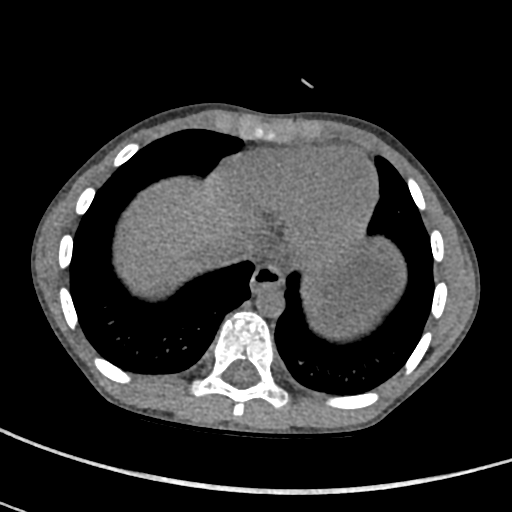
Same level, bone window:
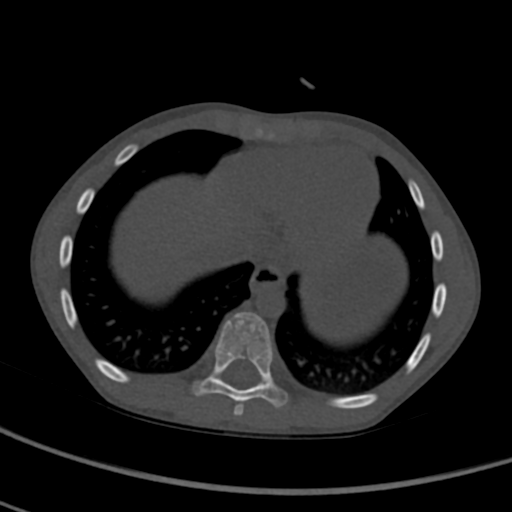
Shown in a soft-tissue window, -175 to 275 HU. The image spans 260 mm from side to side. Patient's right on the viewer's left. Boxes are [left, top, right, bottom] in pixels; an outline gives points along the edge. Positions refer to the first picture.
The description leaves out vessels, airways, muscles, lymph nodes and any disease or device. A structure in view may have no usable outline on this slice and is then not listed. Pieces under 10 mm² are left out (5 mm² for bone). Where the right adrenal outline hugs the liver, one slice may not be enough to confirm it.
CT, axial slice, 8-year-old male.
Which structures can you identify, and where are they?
Spinal canal: [226, 360, 257, 388]
Right lung: outline 189,129 235,136 243,143 237,151 222,157 204,176 171,175 138,191 119,214 114,226 110,247 113,271 132,296 156,303 166,300 198,276 247,261 253,265 249,278 250,295 223,317 208,347 186,369 175,373 128,371 103,357 80,326 70,293 74,236 96,192 120,166 151,142; 53.0 cm²
Left lung: outline 377,156 387,160 406,183 429,236 433,258 431,307 413,350 403,365 386,380 367,391 350,395 318,391 302,385 292,376 274,340 276,322 286,306 284,292 287,279 292,275 299,278 298,292 309,329 320,338 336,344 359,340 375,330 397,304 408,282 407,264 400,249 384,235 369,232 370,220 380,197 374,162; 35.6 cm²
Heart: outline 306,143 343,143 366,153 375,168 376,199 367,229 361,235 305,262 285,264 266,252 241,215 210,185 207,178 224,158 232,154 267,146; 38.5 cm²
Esophagus: [249, 263, 285, 293]; 2.0 cm²
Liver: outline 178,175 205,182 222,198 254,236 265,257 247,258 210,269 185,280 168,296 149,300 131,292 122,280 112,256 115,233 123,213 146,188; 31.1 cm²
Stomach: outline 373,235 384,236 401,253 406,270 403,290 394,306 365,335 346,340 322,337 310,327 304,313 300,291 302,271 306,265 346,244; 21.5 cm²
Bones: [59, 235, 72, 267]; outline 63,288 68,292 71,298 76,315 76,321 72,328 67,323 61,306 60,291; [76, 188, 94, 213]; outline 96,359 105,360 115,366 122,371 129,378 129,380 122,383 110,379 97,368 95,364; [114, 144, 137, 165]; outline 241,312 255,314 265,323 272,351 269,371 273,383 286,393 287,400 276,407 261,397 253,397 244,401 243,412 235,415 234,407 240,403 238,401 222,393 196,395 193,386 195,382 201,382 212,373 216,363 215,349 223,326 233,314 with a hole 239,357 249,359 262,378 255,386 243,390 234,388 218,377; [328, 393, 377, 408]; outline 427,333 429,333 431,336 427,348 416,366 409,373 407,373 406,363 422,337; [408, 179, 425, 209]; [431, 231, 443, 261]; [432, 283, 446, 317]
Skin surface: outline 205,103 230,104 270,113 330,112 370,122 392,135 413,155 437,184 461,222 473,247 479,272 479,299 473,321 444,364 376,423 342,433 259,437 232,435 134,413 106,399 92,385 48,322 34,287 31,255 36,229 53,198 93,154 128,128 167,110